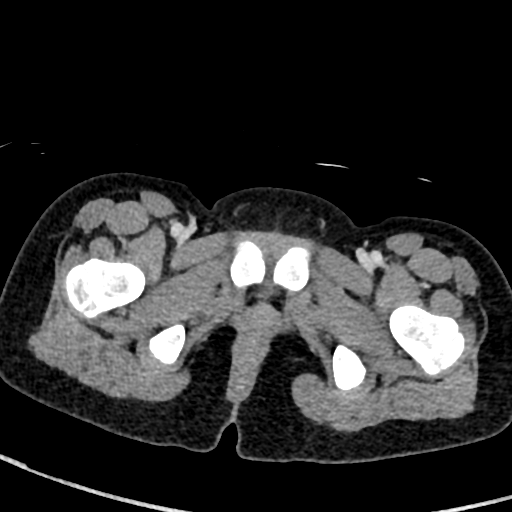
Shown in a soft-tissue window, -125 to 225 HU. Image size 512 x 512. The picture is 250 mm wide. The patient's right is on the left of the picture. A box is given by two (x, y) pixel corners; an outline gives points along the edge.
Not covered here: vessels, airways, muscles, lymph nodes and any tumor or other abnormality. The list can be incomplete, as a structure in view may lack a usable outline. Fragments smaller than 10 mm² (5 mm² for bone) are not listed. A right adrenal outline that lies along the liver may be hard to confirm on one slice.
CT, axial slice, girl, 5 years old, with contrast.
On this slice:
[{"structure": "right proximal femur", "location": ["outline (92, 259) (106, 263) (128, 263) (134, 266) (143, 276) (141, 292) (127, 303) (105, 309) (91, 317) (85, 315) (71, 302) (67, 292) (66, 277) (72, 268)"]},
{"structure": "rectum", "location": ["(242, 332)-(259, 352)"]},
{"structure": "urinary bladder", "location": ["(256, 283)-(277, 297)"]},
{"structure": "left proximal femur", "location": ["outline (405, 306) (419, 308) (431, 315) (449, 317) (455, 321) (457, 329) (463, 337) (463, 349) (451, 364) (435, 373) (428, 373) (396, 340) (390, 329) (390, 320) (396, 309)"]},
{"structure": "other bones", "location": ["(149, 325)-(184, 363)", "(231, 241)-(264, 286)", "(274, 247)-(308, 290)", "(333, 345)-(365, 390)"]},
{"structure": "skin surface", "location": ["outline (116, 172) (173, 180) (205, 200) (215, 200) (253, 187) (294, 189) (319, 196) (363, 223) (412, 216) (439, 220) (466, 231) (487, 249) (510, 278) (510, 428) (469, 445) (341, 467) (263, 462) (244, 457) (228, 440) (206, 451) (189, 451) (127, 439) (51, 409) (1, 383) (1, 282) (26, 236) (45, 209) (63, 192) (86, 179)"]}]